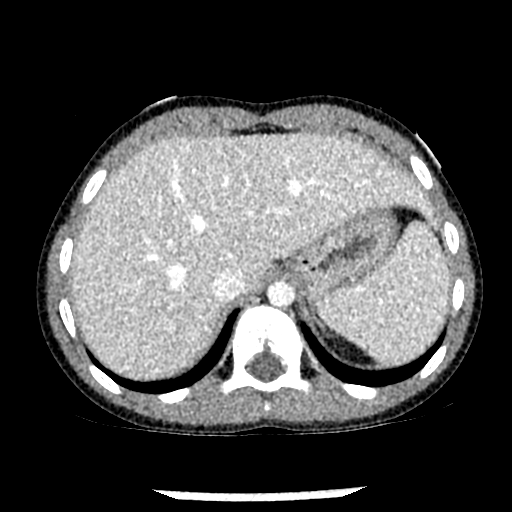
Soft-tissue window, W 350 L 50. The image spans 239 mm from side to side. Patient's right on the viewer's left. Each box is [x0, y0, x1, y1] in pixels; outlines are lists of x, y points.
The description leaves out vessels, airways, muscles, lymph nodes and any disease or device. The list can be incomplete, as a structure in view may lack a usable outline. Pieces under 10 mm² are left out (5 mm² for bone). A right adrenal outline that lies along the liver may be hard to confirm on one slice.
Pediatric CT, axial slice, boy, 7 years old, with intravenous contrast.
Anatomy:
Spinal canal at outline 260,354 272,355 279,358 284,363 284,370 272,379 267,381 263,381 257,378 248,371 247,364 251,359. The right lung is at outline 231,317 232,321 229,334 217,360 200,377 198,377 194,381 182,387 177,387 168,391 141,391 139,389 126,386 118,381 117,379 126,380 134,384 157,384 159,382 169,382 171,380 183,378 198,366 210,353 210,351 218,341 226,323. Left lung: outline 305,329 308,330 315,341 336,362 348,368 360,370 362,372 385,372 388,370 397,370 413,364 430,351 430,354 427,360 414,373 398,381 384,383 382,385 353,383 351,381 341,379 335,375 320,360 307,339. The liver is at outline 298,132 340,136 362,142 383,155 421,187 433,211 437,231 421,212 404,205 358,209 332,223 285,260 277,260 249,289 240,272 218,271 213,278 212,289 225,307 203,349 181,373 169,379 133,380 105,366 87,346 78,329 69,297 69,272 80,222 109,174 159,138. Spleen at outline 415,220 431,228 445,258 447,307 441,330 427,348 406,363 388,366 332,329 318,315 317,304 326,293 367,278 388,257 404,228. The stomach is at outline 365,209 390,210 395,215 399,232 392,248 365,277 327,289 315,303 310,302 290,273 287,261 335,223. Left adrenal gland at outline 308,303 312,305 314,314 324,326 325,331 328,334 332,335 332,337 326,337 324,335 313,318. Skeleton: [60, 240, 71, 270]; [60, 301, 74, 334]; [83, 171, 105, 202]; [91, 367, 118, 392]; [161, 389, 187, 403]; outline 258,306 279,310 295,326 301,342 299,376 307,384 306,389 283,386 269,391 246,385 230,391 224,390 224,384 234,371 233,340 238,323 248,309 with a hole 264,349 279,355 287,366 282,375 267,383 257,380 244,368 245,363 255,353; [345, 384, 375, 399]; [411, 157, 431, 187]; [421, 348, 445, 376]; [444, 223, 458, 251]; [452, 280, 463, 307]. The outer skin contour is at outline 176,96 216,96 252,102 302,96 338,96 385,112 426,144 469,223 482,278 481,310 471,342 452,375 432,396 387,423 363,429 293,433 264,428 232,435 186,435 151,431 128,423 98,406 70,380 49,349 38,316 36,282 44,241 66,194 101,144 144,108.